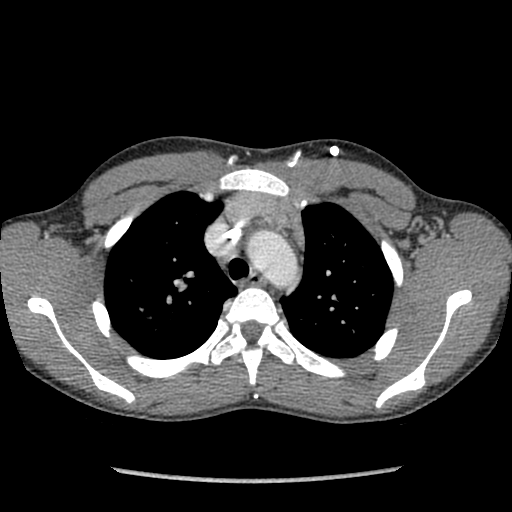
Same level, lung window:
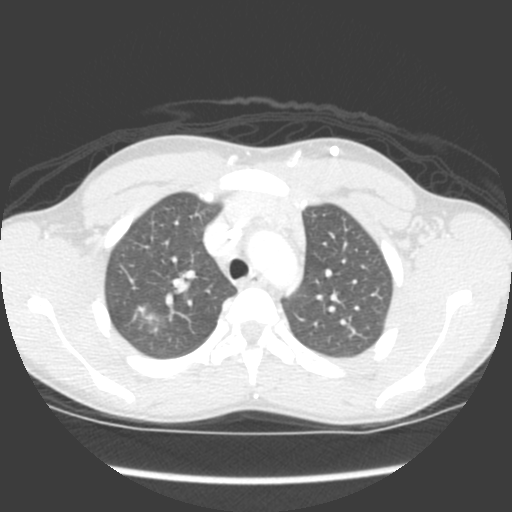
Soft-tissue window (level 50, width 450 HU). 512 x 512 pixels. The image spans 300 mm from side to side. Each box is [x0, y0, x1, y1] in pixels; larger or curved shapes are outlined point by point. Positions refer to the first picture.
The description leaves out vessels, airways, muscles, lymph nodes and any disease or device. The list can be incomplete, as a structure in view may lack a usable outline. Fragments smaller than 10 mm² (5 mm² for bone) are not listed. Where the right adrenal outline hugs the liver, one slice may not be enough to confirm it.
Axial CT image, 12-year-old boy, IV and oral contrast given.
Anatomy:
The right lung is at outline 177,192 189,192 208,204 221,207 203,229 201,240 236,291 222,302 213,330 200,345 183,355 153,357 137,349 114,326 106,304 106,268 112,250 131,225 160,200 with a hole 188,269 192,269 196,276 185,292 177,294 171,281 with a hole 168,293 174,299 171,308 165,303 with a hole 139,305 155,318 150,322 146,320 137,311; about 49.4 cm² on this slice. The thymus is at [225, 192, 295, 224]; about 5.5 cm² on this slice. Spinal canal: [241, 321, 261, 338]. Esophagus at [246, 271, 265, 286]. Left lung at outline 320,204 334,204 349,214 374,241 391,274 391,298 381,333 370,346 351,356 326,355 302,343 292,332 282,306 281,300 296,291 304,276 306,233 302,213 308,206; about 39.9 cm² on this slice. Skeleton: outline 33,297 42,298 51,305 55,320 63,337 93,369 130,392 133,395 133,399 131,401 129,402 116,394 105,391 95,384 87,367 66,347 52,321 46,315 41,313 35,313 29,308 28,301; [92, 302, 109, 334]; outline 125,218 129,218 131,221 126,230 114,243 111,245 106,245 105,239 110,229 119,221; outline 249,288 265,292 288,332 341,373 330,377 306,369 295,359 286,363 266,344 259,343 265,325 255,319 238,323 245,340 242,350 261,352 252,383 240,351 217,364 211,360 205,363 192,361 168,377 145,375 129,363 133,356 170,360 195,351 211,336 218,323 226,320 230,305 239,294; [221, 170, 287, 195]; outline 461,290 468,290 471,293 471,298 468,302 456,308 451,315 443,339 427,360 423,373 423,384 417,389 410,389 393,395 378,406 376,404 376,401 387,388 411,373 427,358 446,323 447,300 452,294; [376, 329, 396, 359]; outline 384,243 394,250 401,263 402,279 399,283 394,277 382,250 382,245. Outer skin contour: outline 166,136 194,136 260,148 315,139 346,140 377,152 433,194 485,209 510,229 511,240 510,298 492,349 467,376 428,405 404,417 370,423 330,423 257,409 179,422 151,421 95,409 43,382 24,363 1,300 1,224 15,216 61,202 116,153 139,142.